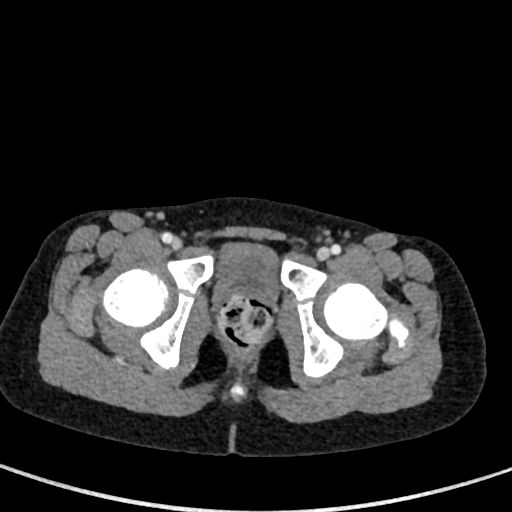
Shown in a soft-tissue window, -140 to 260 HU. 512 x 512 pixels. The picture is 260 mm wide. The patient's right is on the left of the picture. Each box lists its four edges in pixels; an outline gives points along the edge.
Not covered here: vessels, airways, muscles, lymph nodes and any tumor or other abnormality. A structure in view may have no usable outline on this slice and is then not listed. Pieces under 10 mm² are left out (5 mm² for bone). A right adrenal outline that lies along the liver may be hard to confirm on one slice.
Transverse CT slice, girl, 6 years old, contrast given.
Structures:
Urinary bladder: outline (227, 241) (258, 243) (271, 248) (277, 254) (279, 264) (277, 300) (270, 299) (248, 288) (232, 289) (220, 298) (212, 299) (219, 247)
Rectum: outline (235, 293) (244, 293) (257, 297) (267, 302) (274, 309) (274, 320) (268, 335) (253, 351) (244, 355) (238, 355) (231, 351) (220, 339) (214, 326) (216, 309) (226, 298)
Right proximal femur: outline (140, 268) (150, 270) (160, 277) (165, 285) (167, 302) (162, 314) (156, 320) (145, 325) (135, 326) (112, 317) (102, 304) (102, 295) (119, 275)
Left proximal femur: outline (347, 283) (358, 283) (367, 288) (382, 306) (404, 323) (408, 329) (408, 337) (403, 347) (398, 346) (399, 340) (392, 336) (385, 326) (377, 335) (363, 339) (343, 337) (333, 331) (324, 315) (324, 302) (336, 288)
Other bones: outline (181, 293) (193, 298) (193, 301) (180, 340) (178, 362) (174, 367) (164, 368) (151, 357) (140, 343) (140, 340) (144, 334) (159, 327) (174, 314) (178, 306) (179, 294); left=167, top=255, right=212, bottom=293; outline (285, 260) (310, 267) (326, 276) (309, 300) (312, 302) (312, 315) (316, 324) (341, 346) (343, 352) (335, 366) (318, 377) (309, 376) (303, 370) (304, 344) (298, 305) (309, 301) (299, 301) (294, 292) (283, 284) (281, 271)
Skin surface: outline (224, 197) (262, 198) (296, 204) (385, 230) (420, 236) (441, 247) (453, 260) (467, 285) (485, 340) (485, 380) (472, 407) (455, 423) (413, 441) (347, 455) (258, 460) (194, 457) (108, 443) (36, 421) (1, 398) (1, 314) (12, 300) (43, 241) (57, 226) (94, 210) (167, 206)